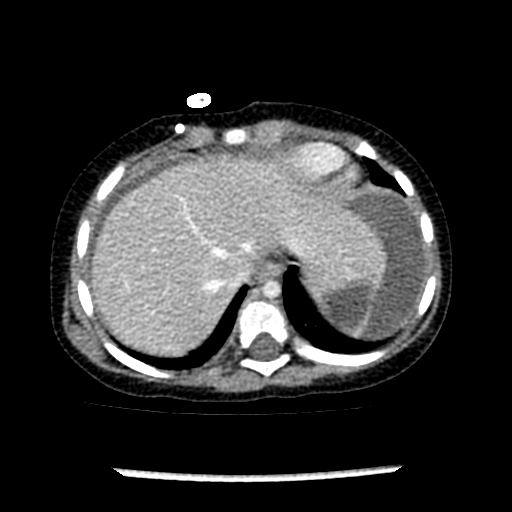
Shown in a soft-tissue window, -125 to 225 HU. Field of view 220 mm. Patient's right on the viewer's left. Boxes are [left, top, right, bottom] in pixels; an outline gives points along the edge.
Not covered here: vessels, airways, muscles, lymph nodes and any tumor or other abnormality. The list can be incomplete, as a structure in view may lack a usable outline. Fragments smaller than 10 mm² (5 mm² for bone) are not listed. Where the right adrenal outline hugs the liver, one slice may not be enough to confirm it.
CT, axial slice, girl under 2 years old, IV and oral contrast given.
Anatomy:
Spinal canal at [250, 334, 278, 361]. Right lung at [146, 358, 171, 367]; outline 242,289 244,290 244,295 237,309 232,328 223,343 211,356 201,364 196,366 188,365 189,357 193,352 198,350 210,337 229,305; 2.4 cm². Left lung: outline 291,268 294,269 302,291 315,314 335,332 356,342 358,344 357,346 346,350 325,349 314,344 311,339 302,334 294,326 286,311 283,295 284,276; [366, 160, 397, 187]; 4.9 cm². Heart at outline 313,140 329,141 349,153 363,170 366,179 365,187 349,197 335,198 318,191 291,173 263,162 266,158 291,146; 6.8 cm². The esophagus is at [261, 259, 282, 279]. Liver at outline 227,156 286,172 320,194 341,200 356,210 372,224 385,246 387,262 383,277 377,283 317,295 306,284 300,257 286,247 268,245 256,254 211,329 196,346 183,353 169,355 137,349 106,324 94,297 92,257 104,221 124,196 149,180 196,159 218,160; 65.3 cm². Bones: [77, 221, 89, 256]; [78, 281, 92, 314]; [97, 167, 123, 199]; outline 107,343 111,344 130,357 159,372 166,374 167,376 160,377 149,375 126,365 117,359 108,350 105,345; [226, 130, 246, 143]; [240, 302, 286, 347]; [241, 355, 288, 375]; outline 303,346 310,346 324,352 340,355 363,355 375,352 379,352 381,353 381,355 367,363 357,366 328,364 317,361 301,354 298,351 298,349 300,349; [358, 144, 373, 157]; [396, 170, 411, 193]; [419, 277, 435, 313]; [422, 217, 431, 239]. The skin surface is at outline 259,104 314,106 356,118 393,139 419,165 441,207 451,246 451,289 436,335 423,354 399,374 339,393 314,392 293,397 268,396 235,401 187,400 171,396 141,397 105,385 65,351 52,324 52,242 60,210 71,186 90,161 109,144 149,120 170,114 227,114.